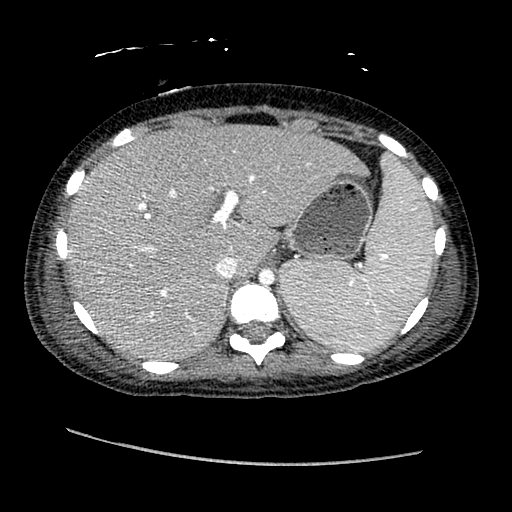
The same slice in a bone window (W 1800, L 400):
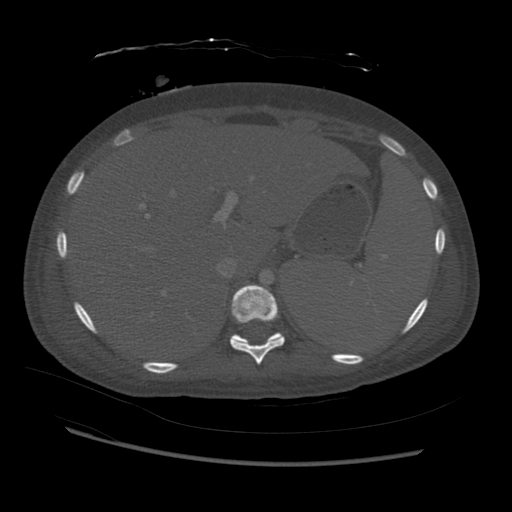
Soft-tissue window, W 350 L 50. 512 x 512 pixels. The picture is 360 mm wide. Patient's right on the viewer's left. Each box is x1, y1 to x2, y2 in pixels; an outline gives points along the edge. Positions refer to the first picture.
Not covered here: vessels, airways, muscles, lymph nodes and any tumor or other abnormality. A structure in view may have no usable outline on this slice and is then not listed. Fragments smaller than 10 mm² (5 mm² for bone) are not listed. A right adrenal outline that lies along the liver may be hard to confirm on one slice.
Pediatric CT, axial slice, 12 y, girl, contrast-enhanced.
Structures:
Liver: outline [212, 124, 261, 125, 328, 139, 349, 150, 369, 172, 366, 176, 334, 177, 309, 198, 265, 256, 232, 286, 219, 332, 206, 347, 180, 358, 141, 359, 121, 350, 103, 335, 77, 291, 68, 243, 74, 204, 89, 172, 111, 152, 149, 134]. Spinal canal: outline [252, 320, 260, 320, 266, 323, 268, 327, 268, 334, 263, 341, 252, 342, 246, 337, 244, 333, 244, 328, 246, 324]. The spleen is at outline [385, 151, 392, 153, 410, 170, 429, 203, 433, 220, 431, 273, 410, 313, 385, 343, 361, 352, 331, 348, 312, 339, 294, 321, 282, 300, 280, 272, 287, 262, 297, 259, 330, 259, 350, 264, 357, 264, 362, 259, 382, 196, 378, 159]. The stomach is at outline [340, 180, 359, 185, 365, 192, 371, 208, 371, 217, 359, 249, 354, 255, 342, 258, 306, 253, 295, 248, 290, 242, 290, 234, 300, 214, 321, 190]. Skeleton: outline [60, 231, 62, 231, 67, 238, 68, 251, 64, 258, 59, 255, 56, 246, 57, 234]; outline [81, 171, 84, 173, 84, 177, 81, 184, 75, 192, 69, 194, 67, 191, 67, 184, 69, 179, 75, 172]; outline [74, 302, 81, 304, 86, 311, 97, 330, 96, 333, 87, 328, 78, 317, 74, 309]; outline [125, 129, 130, 131, 130, 135, 133, 139, 121, 145, 114, 145, 114, 139]; outline [148, 361, 166, 361, 174, 363, 177, 366, 171, 371, 157, 374, 148, 371, 143, 366, 143, 364]; outline [276, 332, 279, 332, 284, 337, 284, 342, 282, 345, 271, 349, 258, 364, 247, 352, 233, 348, 229, 342, 230, 337, 233, 334, 237, 334, 241, 337, 244, 337, 251, 345, 260, 345, 263, 344, 269, 336]; outline [247, 284, 255, 284, 266, 287, 276, 300, 278, 308, 277, 317, 269, 321, 252, 319, 243, 323, 236, 319, 231, 311, 232, 296, 240, 287]; outline [335, 353, 356, 353, 363, 359, 356, 364, 338, 363, 332, 359, 332, 355]; outline [381, 135, 389, 137, 396, 141, 405, 150, 405, 155, 398, 155, 386, 147, 380, 141, 379, 138]; outline [424, 298, 427, 300, 427, 305, 424, 312, 416, 323, 403, 333, 402, 330, 407, 322, 407, 319, 416, 306]; outline [424, 178, 430, 179, 435, 184, 437, 188, 437, 197, 435, 199, 432, 199, 426, 194, 422, 186, 422, 180]; outline [440, 228, 444, 231, 445, 243, 443, 250, 439, 254, 435, 250, 434, 239, 436, 231]. The outer skin contour is at outline [230, 82, 291, 84, 350, 96, 404, 124, 437, 155, 463, 204, 479, 277, 475, 313, 467, 331, 454, 346, 414, 369, 344, 391, 301, 397, 237, 399, 120, 393, 76, 374, 41, 343, 26, 309, 24, 266, 36, 211, 61, 162, 107, 118, 163, 88].